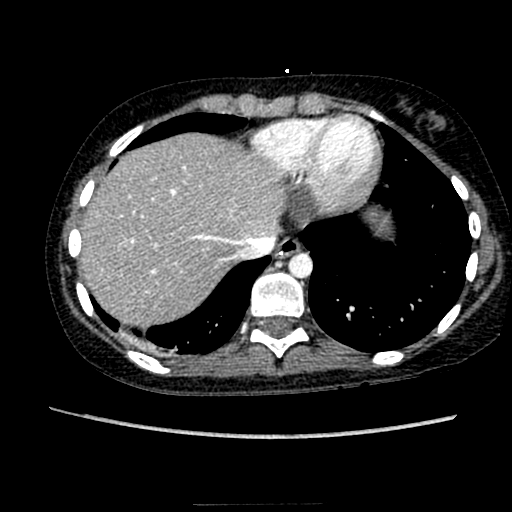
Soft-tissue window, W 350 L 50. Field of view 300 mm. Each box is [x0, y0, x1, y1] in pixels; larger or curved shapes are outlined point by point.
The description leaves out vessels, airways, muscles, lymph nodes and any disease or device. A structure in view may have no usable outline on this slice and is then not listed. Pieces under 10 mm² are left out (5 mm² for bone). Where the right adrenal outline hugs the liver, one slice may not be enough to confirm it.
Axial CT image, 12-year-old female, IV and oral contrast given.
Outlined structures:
[{"structure": "spinal canal", "location": ["[263, 316, 290, 336]"]},
{"structure": "right lung", "location": ["[100, 312, 116, 328]", "outline 186,114 221,114 223,116 235,116 242,118 244,121 238,127 226,131 199,131 196,129 189,129 148,141 141,145 132,145 139,136 145,134 159,124", "outline 264,257 267,257 269,262 251,284 249,301 243,315 234,331 220,345 205,352 182,353 176,343 168,347 159,345 148,337 151,328 172,324 195,312 238,265"]},
{"structure": "left lung", "location": ["outline 382,125 408,142 449,181 467,218 469,254 457,298 426,333 400,347 364,351 333,337 316,320 309,296 314,260 311,250 302,240 302,233 308,226 343,216 361,230 370,246 378,250 393,250 401,245 404,229 394,206 374,194 377,189 390,186 382,176 386,146 380,128 with a hole 351,303 356,310 352,315 354,320 349,322 345,312"]},
{"structure": "heart", "location": ["outline 334,113 355,114 367,120 379,136 382,159 377,180 368,194 351,207 327,216 319,211 302,173 285,174 257,153 251,147 250,139 257,129 275,120 292,117 313,119"]},
{"structure": "esophagus", "location": ["[274, 236, 300, 259]"]},
{"structure": "right breast", "location": ["outline 173,85 183,86 190,92 185,103 117,135 110,135 104,132 104,121 114,109 139,95"]},
{"structure": "left breast", "location": ["outline 333,75 395,79 421,88 441,100 466,124 481,150 483,165 477,178 462,172 421,137 383,111 327,90 325,81"]},
{"structure": "liver", "location": ["outline 186,132 204,132 232,140 279,172 285,181 281,224 273,235 245,239 235,254 239,261 237,264 190,312 156,325 129,325 100,306 85,280 81,264 84,217 97,188 122,155", "[360, 205, 395, 243]"]},
{"structure": "bones", "location": ["[68, 229, 81, 256]", "[76, 283, 92, 315]", "[79, 181, 94, 205]", "outline 139,126 141,127 139,133 123,149 115,155 110,154 112,146 121,137", "outline 131,351 152,357 162,367 167,368 168,371 164,373 159,373 151,371 141,366 129,356 129,353", "outline 298,328 301,328 305,332 307,339 296,341 290,344 279,357 264,343 260,341 252,341 250,339 251,334 255,329 259,330 265,335 268,335 278,340 284,338", "[251, 273, 303, 316]", "[370, 111, 382, 120]", "[374, 351, 402, 364]", "[438, 305, 459, 333]", "[452, 176, 468, 198]", "[466, 253, 477, 280]", "[469, 213, 480, 237]"]},
{"structure": "skin surface", "location": ["outline 288,74 371,74 403,80 442,98 467,123 510,211 510,299 495,338 484,349 460,363 416,377 310,393 242,394 234,397 168,395 133,387 101,373 82,357 66,336 52,303 44,263 50,213 78,149 113,108 151,88 198,78 281,77"]}]